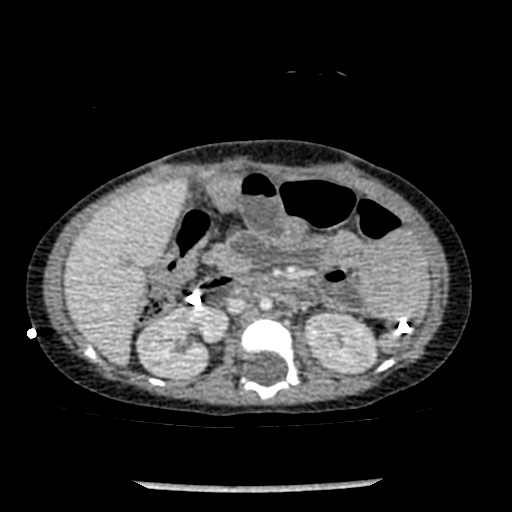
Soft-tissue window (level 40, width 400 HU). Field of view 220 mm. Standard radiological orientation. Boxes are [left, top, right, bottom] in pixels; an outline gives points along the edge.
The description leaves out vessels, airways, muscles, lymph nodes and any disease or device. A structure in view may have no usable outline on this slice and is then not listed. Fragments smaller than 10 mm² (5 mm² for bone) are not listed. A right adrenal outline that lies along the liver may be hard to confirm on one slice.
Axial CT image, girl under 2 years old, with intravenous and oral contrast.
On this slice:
The spinal canal is at outline 263,350 270,350 276,352 284,359 286,364 285,373 282,379 274,385 268,387 255,383 249,378 246,373 246,366 249,359 257,352. The liver is at outline 179,177 188,179 185,196 164,250 149,265 141,267 144,279 129,341 128,360 123,367 93,347 70,316 65,299 68,251 82,226 101,206 133,190; [197, 169, 215, 177]. Duodenum: outline 219,274 234,276 258,275 273,280 297,280 312,290 316,302 312,304 281,293 270,292 256,296 230,295 219,306 206,303 193,303 182,306 177,304 178,296 187,286 208,276. Small intestine: outline 248,172 264,173 274,178 281,174 331,178 373,196 397,212 417,236 429,264 429,299 418,332 408,338 360,315 322,306 316,292 303,280 317,273 314,267 282,264 261,270 220,272 203,265 200,261 202,254 214,242 224,238 229,226 244,227 238,205 242,179. The large intestine is at outline 219,170 232,170 239,176 240,189 235,210 219,216 197,261 196,274 176,295 175,307 147,324 136,327 138,305 148,269 167,249 182,212 197,187; [378, 332, 406, 353]. The right kidney is at outline 193,305 218,308 229,318 227,329 218,341 207,343 198,335 189,333 174,345 174,349 180,352 193,343 202,343 208,351 204,369 193,377 183,379 164,378 148,372 141,365 136,351 139,333 166,313. Left kidney at outline 325,313 348,314 370,328 375,336 378,350 377,359 370,369 359,374 339,373 324,367 312,357 304,341 304,327 311,316. The bones are at [85, 347, 95, 358]; [150, 378, 163, 385]; outline 261,319 277,322 289,333 290,348 292,351 291,360 296,371 298,382 295,384 289,382 286,388 280,388 272,396 266,398 262,398 254,389 246,389 244,387 245,384 247,382 253,382 268,388 279,382 284,382 289,367 285,358 274,350 260,349 249,351 242,345 242,336 245,330 255,321; [378, 360, 393, 370]. Skin surface at outline 262,139 307,141 349,152 402,177 442,211 462,243 471,280 467,321 457,344 444,362 415,385 365,407 300,415 215,417 142,407 94,393 64,375 35,340 27,311 28,267 47,230 91,191 142,164 195,146.